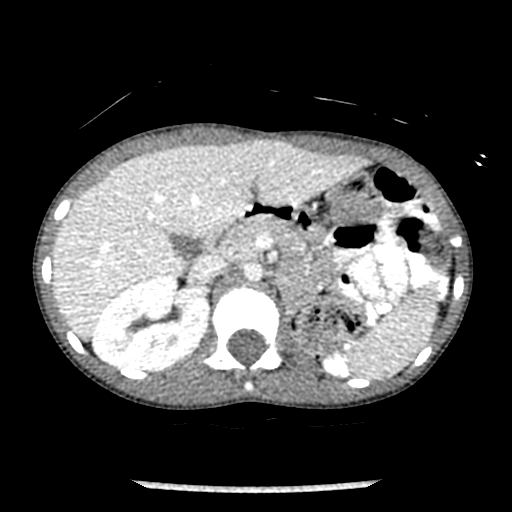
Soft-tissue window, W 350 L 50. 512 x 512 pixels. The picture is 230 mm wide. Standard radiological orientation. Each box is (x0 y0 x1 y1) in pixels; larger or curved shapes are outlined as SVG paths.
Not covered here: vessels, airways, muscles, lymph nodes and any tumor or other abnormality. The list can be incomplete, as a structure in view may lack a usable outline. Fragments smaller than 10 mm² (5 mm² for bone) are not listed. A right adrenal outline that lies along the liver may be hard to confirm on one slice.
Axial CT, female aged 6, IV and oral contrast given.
Anatomy:
The spinal canal is at (231 330 263 363). The liver is at outline M260 140H272L334 156L374 159L375 162L299 203L253 201L244 207L216 241L168 235L167 244L177 255L195 256L197 262L179 277H150L119 291L105 308L91 340L87 343L82 341L60 312L52 287V264L58 234L77 200L112 168L138 156L182 147Z. The gallbladder is at (168 235 200 255). Spleen: outline M431 280L435 282L437 291V311L429 336L419 353L403 369L385 379H361L352 375L348 364V349L364 338L399 302Z. The small intestine is at outline M377 167L389 168L402 176L421 196L432 226L421 234L420 252L436 281L433 288L427 283L421 285L385 311L372 315L360 301L330 289L328 260L293 224L272 217L248 219L243 212L254 201L299 204L320 200L328 218L338 224L377 222L383 215L382 198L372 174Z; (349 325 364 342). Large intestine at outline M318 294L342 297L355 302L363 312V323L358 333L337 349L327 355L313 357L292 338L288 329V321L303 303Z; (325 170 381 223); (418 226 451 274). Right kidney at outline M167 277L176 282L179 309L199 300L208 304L209 323L199 343L183 359L163 369L122 368L102 359L94 350L93 338L108 304L136 283Z. Bones at (42 258 51 281); (54 200 69 219); (67 331 83 352); (120 369 145 379); outline M242 288L262 292L273 302L279 314L274 342L267 343L266 338L253 328L237 329L231 334L225 345L228 352L242 367L216 369L205 361L214 353L218 345V336L213 323L214 312L225 294Z; (253 347 279 369); (348 378 368 387); (415 350 429 365); (452 238 460 245); (455 278 462 295). Skin surface: outline M189 122H218L264 130L317 129L354 134L398 148L433 175L465 227L472 253L473 276L469 301L454 336L422 377L391 397L344 409L313 410L242 403L200 410H167L141 405L108 391L67 358L44 321L33 282L34 247L50 203L82 165L109 146L140 132Z.